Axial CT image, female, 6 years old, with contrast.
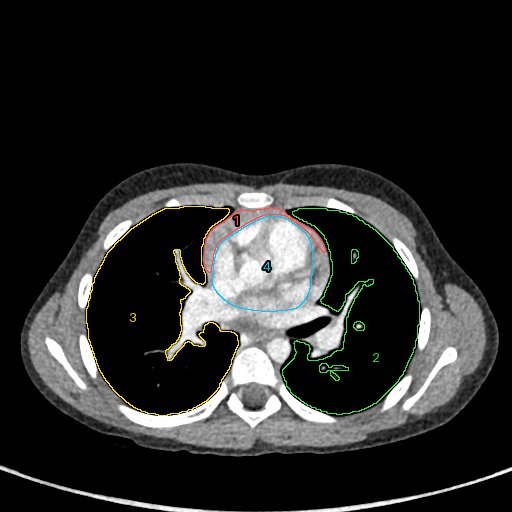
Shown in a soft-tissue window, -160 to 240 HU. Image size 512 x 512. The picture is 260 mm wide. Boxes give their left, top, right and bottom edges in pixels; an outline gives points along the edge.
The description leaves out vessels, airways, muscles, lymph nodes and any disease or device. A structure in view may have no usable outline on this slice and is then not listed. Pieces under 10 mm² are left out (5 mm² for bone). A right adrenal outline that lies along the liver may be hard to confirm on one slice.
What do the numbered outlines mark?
1: thymus
2: left lung
3: right lung
4: heart
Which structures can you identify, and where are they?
- Right lung: outline (183, 206) (228, 208) (229, 212) (209, 229) (203, 239) (203, 284) (195, 282) (186, 272) (180, 251) (173, 251) (179, 282) (190, 292) (180, 300) (181, 331) (176, 342) (165, 351) (167, 359) (170, 360) (187, 341) (203, 346) (205, 342) (198, 334) (208, 322) (215, 323) (221, 331) (234, 332) (238, 345) (219, 387) (206, 401) (187, 411) (158, 415) (133, 407) (105, 380) (88, 339) (86, 308) (94, 277) (114, 244) (152, 214) (164, 208); about 53.4 cm² on this slice
- Thymus: outline (269, 207) (278, 208) (284, 211) (292, 218) (313, 230) (322, 241) (325, 252) (319, 248) (311, 236) (302, 227) (291, 219) (280, 214) (267, 214) (246, 223) (223, 238) (215, 248) (211, 271) (208, 272) (204, 264) (204, 245) (209, 232) (215, 226) (223, 222) (234, 212) (240, 209) (255, 210); about 4.0 cm² on this slice
- Heart: outline (265, 216) (288, 219) (306, 233) (311, 243) (309, 292) (304, 301) (293, 309) (261, 311) (237, 307) (224, 300) (212, 285) (214, 257) (219, 244); about 20.3 cm² on this slice
- Spinal canal: outline (247, 382) (259, 383) (265, 387) (267, 398) (263, 405) (259, 407) (247, 407) (242, 402) (241, 390) (243, 385)
- Esophagus: left=249, top=330, right=268, bottom=347
- Left lung: outline (298, 208) (326, 208) (356, 216) (393, 247) (415, 285) (419, 324) (415, 347) (405, 370) (376, 403) (359, 411) (336, 414) (311, 407) (290, 392) (282, 375) (282, 369) (294, 357) (293, 343) (296, 340) (309, 345) (309, 360) (322, 359) (343, 347) (346, 317) (354, 298) (363, 284) (367, 286) (373, 282) (372, 279) (359, 281) (345, 295) (338, 311) (321, 303) (332, 274) (330, 252) (324, 236) (313, 225) (292, 214) with a hole (322, 363) (329, 367) (342, 365) (348, 369) (321, 372) (319, 366); about 41.8 cm² on this slice
- Skeleton: outline (47, 338) (53, 340) (59, 345) (67, 362) (77, 376) (84, 383) (85, 388) (81, 388) (75, 382) (64, 366) (50, 352) (46, 343); left=78, top=274, right=91, bottom=307; outline (81, 336) (84, 336) (86, 339) (93, 356) (96, 369) (94, 377) (86, 368) (81, 356) (79, 343); left=104, top=221, right=130, bottom=248; outline (223, 383) (227, 388) (227, 392) (217, 405) (207, 416) (189, 423) (170, 427) (146, 426) (131, 420) (120, 409) (120, 406) (124, 406) (137, 412) (153, 416) (173, 416) (182, 414) (201, 406) (211, 399) (221, 388); outline (232, 394) (236, 395) (242, 405) (242, 409) (246, 412) (260, 412) (264, 410) (267, 401) (272, 395) (274, 395) (278, 399) (280, 406) (276, 411) (271, 413) (252, 427) (243, 418) (233, 411) (228, 405) (228, 401); outline (248, 348) (257, 348) (267, 356) (273, 368) (273, 374) (276, 379) (274, 385) (263, 384) (256, 381) (248, 381) (235, 384) (234, 383) (232, 369) (235, 359) (241, 352); left=238, top=193, right=269, bottom=207; outline (282, 385) (296, 400) (313, 410) (329, 416) (334, 420) (331, 422) (318, 422) (306, 419) (301, 416) (288, 404) (281, 395) (280, 387); left=327, top=199, right=353, bottom=211; outline (407, 376) (410, 376) (411, 379) (403, 395) (392, 406) (384, 409) (385, 401) (390, 392); left=394, top=239, right=418, bottom=276; outline (448, 347) (452, 347) (455, 349) (457, 355) (456, 358) (452, 362) (442, 366) (431, 379) (423, 393) (409, 408) (404, 409) (404, 403) (418, 392) (444, 350); left=418, top=309, right=430, bottom=348
- Outer skin contour: outline (173, 163) (205, 164) (249, 174) (313, 164) (343, 164) (379, 174) (400, 187) (418, 205) (447, 251) (479, 288) (493, 314) (498, 335) (497, 351) (487, 377) (474, 396) (444, 424) (395, 445) (341, 455) (276, 453) (245, 459) (149, 451) (94, 431) (54, 406) (38, 390) (24, 366) (21, 333) (26, 316) (102, 197) (133, 174)